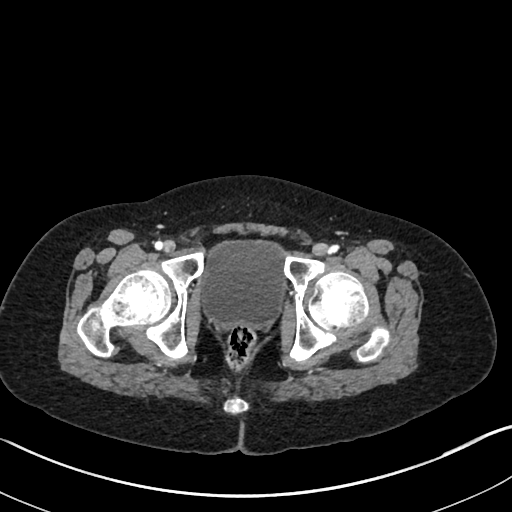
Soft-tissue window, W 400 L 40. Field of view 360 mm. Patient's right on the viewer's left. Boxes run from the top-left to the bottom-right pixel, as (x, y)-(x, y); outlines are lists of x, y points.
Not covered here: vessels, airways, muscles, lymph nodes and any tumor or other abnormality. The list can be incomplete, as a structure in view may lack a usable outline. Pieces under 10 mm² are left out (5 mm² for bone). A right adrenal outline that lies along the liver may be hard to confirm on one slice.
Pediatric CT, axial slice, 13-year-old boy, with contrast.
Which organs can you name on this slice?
Urinary bladder, rectum, right proximal femur and left femoral head.
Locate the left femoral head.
Outline (332, 273) (345, 273) (352, 276) (363, 289) (368, 311) (364, 320) (354, 327) (338, 331) (328, 330) (320, 326) (310, 313) (309, 303) (315, 290) (315, 284) (322, 277); outline (377, 326) (387, 331) (387, 344) (384, 345) (379, 353) (374, 357) (364, 361) (358, 360) (356, 357) (357, 349) (372, 337) (372, 332).
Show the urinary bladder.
Outline (234, 240) (267, 240) (284, 251) (282, 302) (274, 321) (262, 325) (237, 322) (218, 325) (203, 310) (202, 287) (210, 251) (217, 244).
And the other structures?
Rectum: outline (240, 324) (250, 327) (254, 331) (256, 338) (244, 365) (237, 370) (233, 370) (230, 368) (226, 360) (226, 346) (231, 328) (234, 325)
Right proximal femur: outline (142, 270) (158, 274) (167, 283) (170, 292) (168, 311) (154, 323) (111, 326) (108, 329) (108, 340) (113, 348) (109, 354) (103, 356) (92, 352) (77, 331) (78, 323) (88, 311) (102, 305) (127, 275)
Other bones: outline (198, 252) (203, 255) (203, 269) (185, 288) (186, 309) (183, 320) (183, 336) (187, 351) (181, 357) (172, 358) (166, 355) (146, 333) (150, 327) (157, 326) (163, 322) (178, 304) (178, 295) (173, 280) (163, 270) (162, 263) (173, 258); outline (234, 398) (238, 398) (244, 401) (247, 404) (247, 409) (237, 413) (226, 411) (224, 408) (225, 403) (228, 400); outline (288, 256) (317, 260) (324, 265) (323, 271) (307, 282) (301, 301) (303, 312) (307, 318) (324, 333) (330, 333) (335, 336) (335, 339) (330, 344) (319, 348) (306, 359) (299, 361) (290, 355) (296, 338) (295, 297) (297, 292) (292, 281) (284, 273) (284, 265)
Skin surface: outline (242, 174) (279, 178) (307, 186) (416, 224) (446, 242) (475, 276) (493, 317) (496, 348) (486, 376) (440, 407) (383, 433) (263, 457) (243, 453) (170, 453) (114, 441) (53, 419) (21, 401) (1, 383) (1, 297) (27, 254) (52, 227) (91, 208) (141, 202) (192, 182)